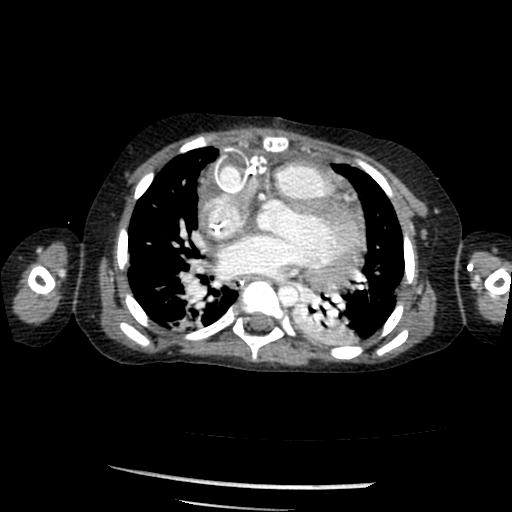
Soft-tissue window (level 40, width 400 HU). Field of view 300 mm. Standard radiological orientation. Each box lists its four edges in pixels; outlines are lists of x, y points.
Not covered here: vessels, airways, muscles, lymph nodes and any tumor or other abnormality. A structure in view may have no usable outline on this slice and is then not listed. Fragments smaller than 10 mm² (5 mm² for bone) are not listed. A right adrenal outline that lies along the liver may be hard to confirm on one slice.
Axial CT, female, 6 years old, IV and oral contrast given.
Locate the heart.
Outline (280, 157) (315, 161) (334, 174) (347, 190) (359, 220) (361, 245) (355, 265) (343, 277) (325, 283) (306, 284) (266, 275) (228, 272) (212, 254) (202, 230) (201, 207) (216, 198) (239, 194) (266, 164).
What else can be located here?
- Right lung: outline (207, 146) (214, 147) (218, 153) (199, 178) (197, 226) (190, 238) (200, 256) (180, 277) (187, 300) (198, 308) (211, 298) (213, 290) (223, 287) (234, 290) (237, 297) (219, 318) (207, 325) (198, 317) (187, 317) (165, 326) (145, 312) (130, 288) (127, 276) (129, 222) (136, 202) (169, 160)
- Esophagus: left=230, top=276, right=248, bottom=288
- Spinal canal: left=249, top=312, right=269, bottom=330
- Left lung: outline (335, 164) (358, 168) (377, 183) (393, 206) (402, 233) (403, 275) (395, 306) (382, 325) (367, 337) (359, 335) (350, 326) (345, 314) (345, 296) (360, 290) (366, 280) (363, 273) (367, 252) (365, 220) (355, 190) (335, 171)
- Skeleton: left=28, top=266, right=54, bottom=294; left=117, top=230, right=127, bottom=268; left=120, top=323, right=148, bottom=345; outline (127, 296) (133, 298) (144, 312) (146, 316) (146, 325) (140, 323) (129, 310) (126, 303); left=135, top=174, right=152, bottom=197; left=180, top=137, right=205, bottom=151; outline (230, 308) (232, 309) (233, 319) (227, 325) (203, 339) (193, 339) (188, 337) (190, 334) (202, 328) (206, 328) (218, 321) (226, 314); outline (239, 318) (242, 320) (243, 333) (247, 336) (263, 337) (268, 335) (276, 327) (280, 329) (283, 334) (277, 339) (261, 345) (257, 349) (255, 357) (253, 357) (250, 346) (233, 329); left=243, top=281, right=282, bottom=318; left=264, top=137, right=287, bottom=151; left=282, top=317, right=293, bottom=335; left=332, top=346, right=361, bottom=359; outline (359, 162) (363, 162) (372, 167) (385, 179) (391, 190) (391, 195) (389, 195) (383, 189) (376, 180) (362, 167); left=377, top=330, right=407, bottom=354; left=382, top=306, right=402, bottom=335; left=404, top=237, right=414, bottom=282; left=484, top=268, right=509, bottom=295
- Outer skin contour: outline (190, 112) (241, 117) (276, 116) (307, 124) (349, 128) (410, 150) (435, 175) (466, 228) (510, 236) (510, 302) (497, 334) (489, 340) (459, 335) (428, 355) (387, 369) (363, 373) (247, 371) (201, 362) (130, 365) (101, 353) (72, 324) (41, 345) (23, 343) (14, 334) (1, 299) (1, 264) (35, 232) (46, 228) (79, 228) (104, 179) (132, 139) (159, 120)